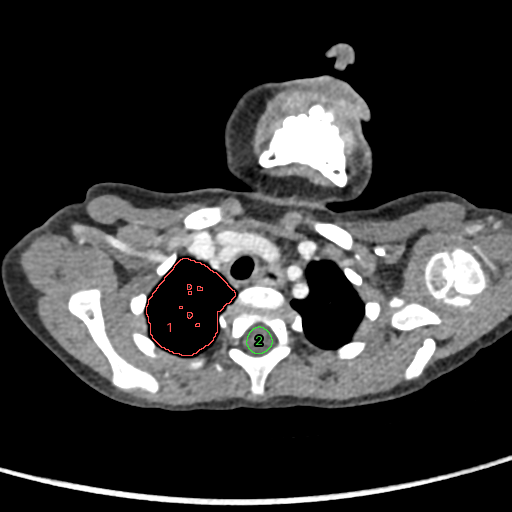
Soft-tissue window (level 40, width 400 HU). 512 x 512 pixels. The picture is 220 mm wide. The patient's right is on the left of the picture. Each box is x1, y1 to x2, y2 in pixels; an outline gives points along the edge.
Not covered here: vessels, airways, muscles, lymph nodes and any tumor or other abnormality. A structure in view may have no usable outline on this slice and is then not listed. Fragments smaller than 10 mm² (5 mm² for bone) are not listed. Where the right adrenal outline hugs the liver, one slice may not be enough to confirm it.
Transverse CT slice, male, 3 years old, contrast given.
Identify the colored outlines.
1: right lung
2: spinal canal
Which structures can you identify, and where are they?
Spinal canal at x1=246 y1=326 x2=272 y2=353. Right lung at outline [182, 258, 204, 264, 235, 292, 231, 301, 217, 312, 217, 332, 213, 340, 192, 355, 173, 353, 161, 347, 150, 334, 146, 314, 148, 299]. The left lung is at outline [313, 262, 330, 262, 343, 275, 363, 306, 363, 314, 351, 330, 349, 338, 336, 347, 322, 347, 311, 340, 304, 330, 302, 323, 304, 318, 292, 304, 295, 300, 307, 300, 310, 297, 307, 270]. Esophagus: x1=255 y1=265 x2=285 y2=287. Bones at outline [93, 289, 99, 291, 99, 304, 104, 331, 111, 347, 124, 361, 147, 373, 155, 380, 157, 389, 154, 392, 140, 386, 123, 388, 116, 385, 113, 382, 114, 374, 108, 358, 94, 341, 85, 323, 70, 311, 68, 305, 70, 298, 74, 294]; x1=130 y1=294 x2=145 y2=314; x1=133 y1=333 x2=154 y2=357; x1=157 y1=254 x2=175 y2=275; x1=184 y1=208 x2=220 y2=229; x1=220 y1=319 x2=224 y2=325; outline [243, 314, 256, 315, 268, 320, 277, 318, 280, 319, 285, 326, 287, 338, 285, 345, 289, 348, 289, 352, 267, 373, 263, 381, 261, 393, 255, 393, 252, 390, 252, 379, 250, 375, 230, 356, 229, 352, 232, 349, 237, 349, 248, 356, 257, 358, 269, 353, 276, 348, 280, 342, 271, 327, 262, 319, 255, 320, 239, 337, 234, 337, 232, 335, 233, 322]; x1=239 y1=286 x2=282 y2=308; outline [315, 105, 321, 106, 325, 112, 332, 113, 333, 120, 330, 123, 337, 127, 338, 135, 344, 142, 346, 182, 342, 186, 335, 184, 308, 164, 293, 161, 264, 167, 259, 162, 261, 150, 272, 140, 275, 131, 282, 127, 282, 122, 291, 115, 297, 116, 301, 113, 308, 115, 309, 110]; x1=293 y1=319 x2=300 y2=329; x1=315 y1=224 x2=351 y2=249; x1=339 y1=342 x2=364 y2=358; x1=346 y1=270 x2=360 y2=283; x1=366 y1=302 x2=379 y2=320; x1=392 y1=304 x2=440 y2=330; outline [428, 338, 434, 342, 435, 347, 433, 353, 423, 366, 419, 374, 409, 378, 407, 377, 406, 370, 413, 361, 417, 351, 424, 344, 424, 341]; x1=426 y1=249 x2=484 y2=305. Skin surface at outline [339, 54, 345, 57, 344, 74, 367, 112, 372, 166, 366, 197, 370, 201, 382, 202, 421, 191, 442, 191, 482, 206, 510, 210, 510, 335, 413, 393, 356, 407, 154, 409, 117, 401, 84, 382, 31, 332, 1, 292, 1, 255, 54, 213, 102, 184, 122, 183, 168, 192, 224, 184, 229, 177, 225, 132, 238, 101, 251, 89, 265, 83, 321, 74, 333, 66].